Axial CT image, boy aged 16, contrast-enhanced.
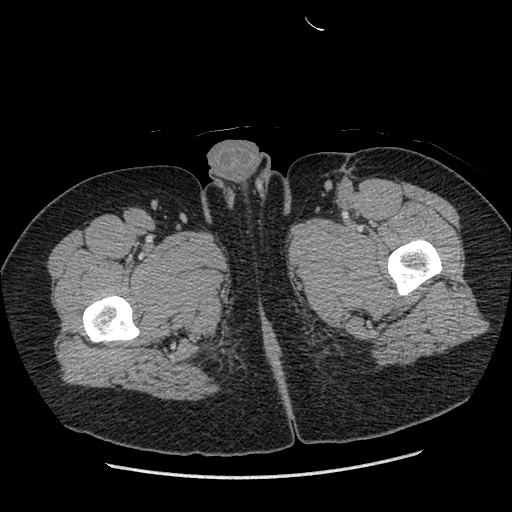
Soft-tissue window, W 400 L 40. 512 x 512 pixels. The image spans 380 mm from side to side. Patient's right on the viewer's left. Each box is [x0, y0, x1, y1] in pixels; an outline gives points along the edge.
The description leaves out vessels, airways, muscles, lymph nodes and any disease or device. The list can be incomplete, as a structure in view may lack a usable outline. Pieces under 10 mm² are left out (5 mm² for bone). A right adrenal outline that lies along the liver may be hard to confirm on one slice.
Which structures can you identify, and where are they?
Right proximal femur: [83, 297, 137, 342]; 10.4 cm²
Left proximal femur: [388, 241, 440, 295]; 10.6 cm²
Skin surface: outline 229,139 253,143 279,170 288,168 304,156 320,152 354,152 378,146 412,150 451,168 494,207 510,228 510,293 487,363 460,405 429,421 372,439 348,443 295,443 271,453 234,457 164,455 128,449 74,431 62,422 36,386 18,349 1,293 2,263 32,219 74,185 98,174 140,166 173,166 203,179 208,173 210,150 217,143